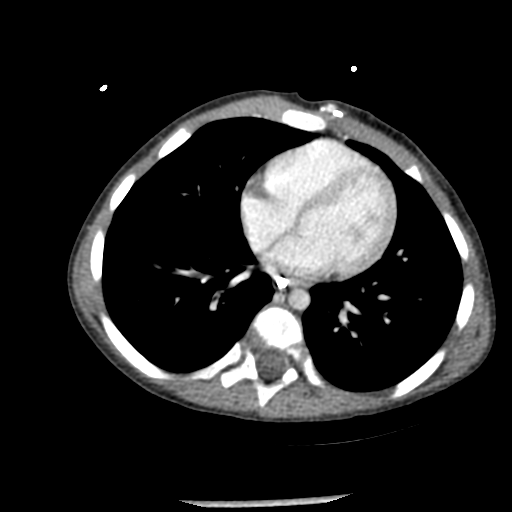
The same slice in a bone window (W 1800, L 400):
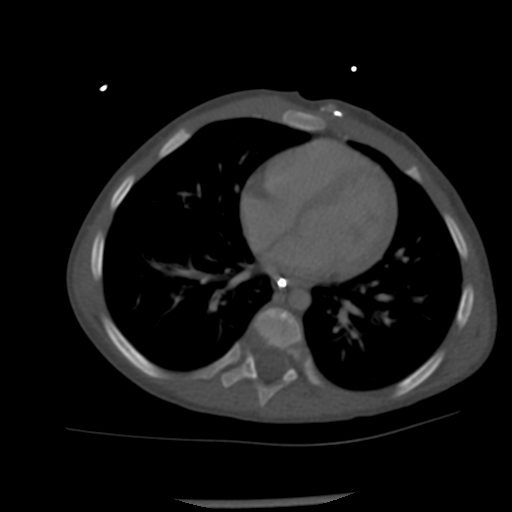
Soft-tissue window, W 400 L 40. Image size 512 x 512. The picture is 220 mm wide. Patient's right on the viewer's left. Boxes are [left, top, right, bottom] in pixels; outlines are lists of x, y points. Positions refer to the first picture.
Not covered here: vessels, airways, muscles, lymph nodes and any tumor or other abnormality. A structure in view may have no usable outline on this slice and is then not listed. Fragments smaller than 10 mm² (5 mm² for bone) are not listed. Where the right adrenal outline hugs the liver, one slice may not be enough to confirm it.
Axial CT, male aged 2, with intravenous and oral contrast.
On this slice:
Spinal canal: [255, 348, 287, 379]
Right lung: outline 232,118 260,118 291,129 290,146 261,163 241,188 237,184 233,187 239,193 241,233 254,261 240,263 242,269 236,273 226,267 221,274 200,271 191,263 184,267 152,260 150,265 169,276 198,280 200,284 226,279 224,286 211,294 207,303 209,312 215,312 226,303 221,298 228,290 256,274 265,274 269,278 271,298 254,313 242,335 220,357 196,369 174,371 157,365 141,353 114,322 104,297 106,236 116,210 142,177 203,126
Left lung: [300, 132, 311, 142]; outline 352,143 365,144 381,152 425,191 445,223 461,266 461,294 451,325 439,346 402,379 365,391 340,387 321,373 306,342 302,322 312,302 311,290 315,286 339,284 368,270 382,258 396,229 398,198 393,182 378,163 355,149 with a hole 342,299 348,299 363,314 348,315 350,326 359,334 357,339 344,329 332,331
Heart: outline 322,137 341,142 385,173 395,196 395,220 382,253 361,271 338,281 298,280 266,267 255,255 242,226 241,198 249,180 272,158
Esophagus: [274, 274, 292, 295]
Bones: [90, 231, 103, 279]; outline 104,317 111,322 126,341 140,355 166,376 149,376 132,364 110,339 104,326; [110, 175, 134, 209]; [159, 128, 189, 157]; outline 236,344 239,345 240,353 239,357 235,361 228,363 210,377 195,377 223,358; outline 248,353 253,357 254,360 254,366 257,374 256,378 253,379 249,377 242,377 227,387 225,387 222,384 222,375 239,368 246,360; [254, 308, 301, 358]; [257, 384, 282, 405]; [282, 110, 324, 129]; [282, 368, 297, 383]; [304, 358, 319, 384]; outline 440,352 443,353 441,361 423,381 409,391 401,395 395,395 398,385 401,382 417,371; [406, 166, 420, 180]; [445, 214, 468, 258]; [457, 285, 473, 327]
Skin surface: outline 247,91 286,92 360,108 406,136 446,179 481,242 495,304 491,346 483,361 470,374 427,397 377,413 333,421 272,423 207,413 164,399 125,375 91,340 72,306 68,265 76,238 92,207 118,171 169,124 209,102